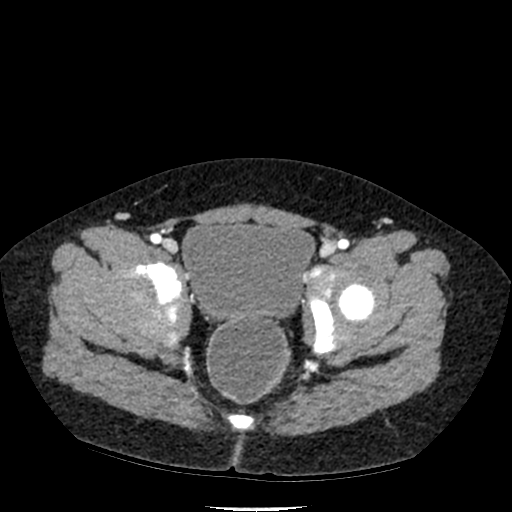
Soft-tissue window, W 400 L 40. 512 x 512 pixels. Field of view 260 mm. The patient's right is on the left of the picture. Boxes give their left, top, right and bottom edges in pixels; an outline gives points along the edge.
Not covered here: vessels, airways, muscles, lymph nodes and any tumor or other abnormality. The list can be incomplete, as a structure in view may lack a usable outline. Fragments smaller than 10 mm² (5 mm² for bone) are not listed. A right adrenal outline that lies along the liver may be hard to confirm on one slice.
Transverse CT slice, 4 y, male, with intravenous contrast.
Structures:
Right femoral head: left=133, top=290, right=144, bottom=300. Urinary bladder at outline (224, 224) (287, 228) (313, 238) (313, 252) (301, 279) (301, 294) (291, 312) (283, 316) (217, 318) (202, 306) (190, 282) (183, 241) (186, 233) (194, 227); 26.7 cm². Rectum at outline (244, 317) (263, 318) (276, 324) (283, 332) (288, 348) (287, 363) (279, 379) (264, 395) (249, 402) (235, 401) (223, 394) (212, 382) (207, 368) (208, 344) (215, 329) (224, 322); 14.4 cm². Left femoral head: left=339, top=284, right=373, bottom=319; 2.5 cm². Other bones at outline (159, 262) (172, 268) (176, 274) (176, 279) (181, 284) (179, 295) (165, 303) (159, 302) (157, 291) (153, 281) (148, 275) (145, 273) (138, 274) (135, 271) (136, 267) (139, 265) (147, 266) (149, 264) (156, 264); left=168, top=307, right=175, bottom=321; left=230, top=415, right=252, bottom=427; left=310, top=298, right=334, bottom=352. Skin surface at outline (243, 157) (312, 162) (377, 184) (475, 240) (510, 277) (510, 299) (478, 380) (447, 424) (412, 456) (372, 469) (304, 477) (162, 465) (115, 453) (79, 438) (64, 424) (38, 389) (22, 358) (1, 300) (1, 254) (45, 224) (133, 182) (187, 164).